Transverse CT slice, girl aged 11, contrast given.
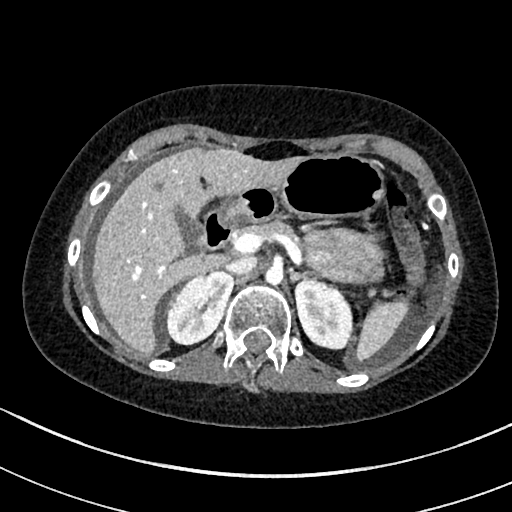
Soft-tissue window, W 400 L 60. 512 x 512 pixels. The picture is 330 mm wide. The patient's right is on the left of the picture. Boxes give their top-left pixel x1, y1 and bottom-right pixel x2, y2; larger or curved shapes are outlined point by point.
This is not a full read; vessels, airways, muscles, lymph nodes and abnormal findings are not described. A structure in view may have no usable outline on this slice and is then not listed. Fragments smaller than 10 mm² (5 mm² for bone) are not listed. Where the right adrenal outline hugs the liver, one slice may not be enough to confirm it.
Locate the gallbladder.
Outline [178, 211, 187, 215, 195, 225, 195, 243, 200, 247, 200, 252, 198, 254, 193, 254, 186, 257, 183, 255, 185, 249, 185, 242, 175, 221, 175, 214]; area 2.8 cm².
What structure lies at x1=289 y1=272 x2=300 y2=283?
Left adrenal.
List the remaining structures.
Liver: outline [193, 148, 235, 150, 265, 161, 306, 157, 286, 174, 277, 189, 252, 185, 216, 197, 198, 210, 195, 219, 182, 210, 174, 213, 173, 220, 183, 242, 183, 259, 219, 253, 229, 254, 231, 259, 217, 268, 183, 279, 158, 299, 151, 320, 154, 345, 151, 352, 145, 353, 130, 346, 116, 333, 100, 307, 94, 279, 94, 249, 108, 212, 130, 183, 153, 163]; area 73.1 cm²
Right kidney: outline [215, 271, 226, 272, 233, 279, 233, 289, 219, 323, 208, 336, 200, 341, 191, 344, 176, 342, 170, 335, 167, 326, 167, 313, 170, 306, 188, 282, 198, 276, 209, 275]; area 14.1 cm²
Duodenum: x1=201 y1=208 x2=232 y2=250; x1=306 y1=249 x2=335 y2=272; area 6.3 cm²
Stomach: x1=219 y1=186 x2=277 y2=226; outline [338, 153, 363, 156, 380, 168, 384, 177, 384, 190, 377, 209, 369, 215, 353, 218, 305, 217, 286, 209, 282, 203, 281, 189, 293, 168, 306, 158]; area 31.0 cm²
Pancreas: outline [272, 221, 280, 221, 290, 225, 300, 242, 302, 251, 287, 235, 281, 232, 274, 232, 268, 235, 260, 235, 247, 232, 238, 234, 242, 228, 247, 226]; x1=367 y1=288 x2=376 y2=297; x1=382 y1=290 x2=391 y2=297; area 3.3 cm²
Vertebral canal: x1=245 y1=330 x2=269 y2=354
Left kidney: outline [310, 280, 320, 281, 331, 286, 344, 297, 349, 305, 352, 328, 347, 344, 341, 349, 327, 348, 314, 343, 302, 328, 297, 312, 295, 288, 298, 283]; area 12.8 cm²
Small bowel: outline [332, 228, 350, 228, 362, 233, 385, 232, 385, 239, 380, 244, 384, 258, 384, 277, 381, 282, 339, 283, 322, 275, 336, 266, 336, 258, 329, 249, 323, 247, 314, 247, 305, 252, 304, 236, 311, 231]; area 13.8 cm²
Spleen: outline [388, 302, 406, 302, 409, 306, 392, 336, 376, 352, 366, 359, 360, 360, 357, 356, 357, 349, 365, 319, 369, 311, 374, 306]; area 7.3 cm²
Large bowel: outline [389, 180, 398, 183, 409, 197, 413, 220, 425, 259, 426, 280, 417, 289, 415, 298, 410, 300, 396, 300, 393, 298, 394, 291, 406, 281, 406, 275, 384, 204, 385, 189]; area 11.9 cm²
Bone: x1=68 y1=239 x2=80 y2=265; outline [84, 306, 86, 306, 92, 313, 98, 327, 98, 333, 94, 332, 86, 323, 82, 313, 82, 308]; x1=90 y1=182 x2=109 y2=205; x1=149 y1=359 x2=174 y2=371; outline [254, 286, 267, 287, 283, 297, 290, 313, 289, 344, 291, 345, 292, 340, 296, 338, 302, 348, 302, 353, 295, 355, 290, 347, 287, 347, 286, 362, 281, 371, 276, 369, 273, 360, 266, 353, 271, 345, 271, 338, 259, 327, 243, 337, 245, 351, 231, 365, 224, 367, 228, 350, 224, 330, 227, 310, 242, 290]; x1=337 y1=373 x2=367 y2=386; x1=416 y1=325 x2=434 y2=349; x1=428 y1=194 x2=446 y2=219; x1=448 y1=253 x2=458 y2=277
Body surface (skin): outline [205, 84, 284, 84, 366, 94, 409, 110, 447, 140, 473, 182, 487, 224, 497, 274, 498, 307, 493, 340, 482, 362, 466, 379, 437, 397, 375, 419, 304, 429, 246, 429, 193, 423, 132, 407, 73, 380, 41, 353, 24, 317, 22, 279, 34, 230, 54, 188, 85, 144, 120, 112, 163, 92]